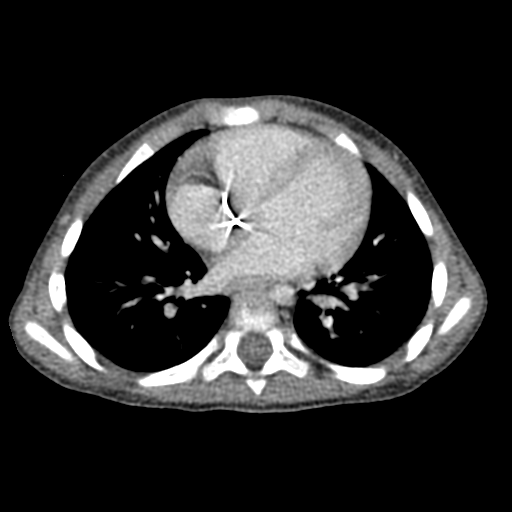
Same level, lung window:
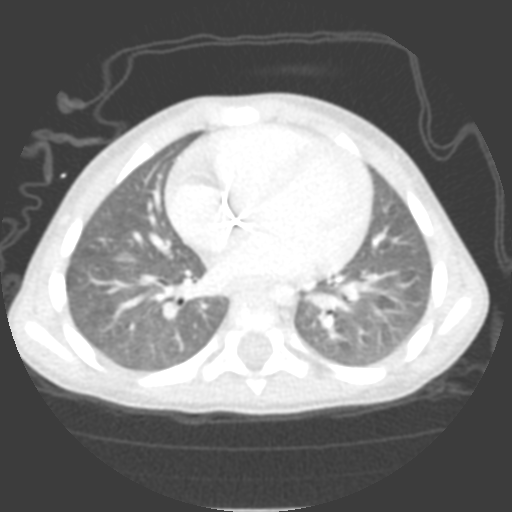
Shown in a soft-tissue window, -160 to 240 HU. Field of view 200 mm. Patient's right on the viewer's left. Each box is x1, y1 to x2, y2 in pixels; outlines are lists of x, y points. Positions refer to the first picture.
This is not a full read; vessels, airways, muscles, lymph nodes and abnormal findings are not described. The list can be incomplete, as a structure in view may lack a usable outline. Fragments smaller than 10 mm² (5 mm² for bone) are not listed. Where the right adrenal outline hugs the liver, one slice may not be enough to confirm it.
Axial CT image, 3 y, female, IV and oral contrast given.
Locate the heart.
Outline [260, 123, 289, 126, 319, 136, 349, 153, 365, 170, 371, 190, 367, 223, 359, 244, 338, 268, 323, 275, 299, 279, 250, 275, 212, 260, 184, 240, 174, 227, 165, 194, 170, 173, 181, 155, 210, 134, 234, 126].
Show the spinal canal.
Outline [252, 336, 262, 338, 266, 341, 269, 346, 269, 353, 266, 359, 262, 363, 257, 365, 251, 365, 246, 363, 239, 353, 240, 343, 244, 339].
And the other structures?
- Right lung: outline [197, 131, 201, 134, 175, 158, 162, 192, 156, 187, 152, 192, 153, 202, 149, 202, 147, 207, 159, 207, 163, 203, 172, 227, 199, 257, 205, 270, 200, 277, 193, 278, 191, 271, 186, 269, 183, 280, 177, 285, 163, 285, 149, 274, 142, 275, 139, 282, 159, 287, 151, 297, 160, 303, 163, 316, 168, 320, 176, 316, 179, 309, 176, 301, 180, 298, 187, 301, 224, 297, 229, 302, 227, 311, 209, 340, 185, 360, 162, 369, 130, 369, 93, 346, 76, 327, 68, 306, 66, 269, 84, 226, 102, 201, 157, 152] with a hole [151, 233, 171, 242, 167, 254, 153, 245, 149, 239] with a hole [137, 295, 143, 296, 138, 304, 115, 314, 122, 302]
- Left lung: outline [370, 168, 381, 175, 403, 200, 423, 236, 431, 261, 429, 297, 418, 323, 390, 353, 365, 365, 345, 365, 323, 356, 310, 346, 298, 333, 294, 315, 303, 294, 304, 299, 319, 310, 317, 318, 321, 326, 335, 340, 340, 336, 335, 330, 331, 311, 348, 312, 361, 294, 373, 292, 374, 284, 383, 277, 377, 273, 364, 273, 361, 281, 346, 281, 341, 273, 360, 247, 370, 223, 374, 194]; x1=315 y1=280 x2=335 y2=293
- Esophagus: x1=241 y1=278 x2=268 y2=292
- Skeleton: outline [29, 322, 41, 327, 63, 347, 70, 354, 70, 356, 68, 358, 64, 358, 37, 339, 32, 337, 26, 330, 26, 325]; x1=48 y1=273 x2=65 y2=309; x1=61 y1=221 x2=81 y2=255; x1=65 y1=325 x2=100 y2=369; outline [144, 144, 146, 144, 153, 151, 152, 153, 137, 164, 120, 180, 118, 180, 118, 177, 123, 168, 140, 147]; outline [213, 340, 215, 340, 216, 343, 215, 348, 206, 356, 197, 367, 195, 373, 190, 378, 181, 382, 163, 385, 146, 386, 142, 383, 144, 379, 153, 374, 178, 366, 191, 359]; outline [231, 332, 241, 332, 241, 335, 236, 346, 236, 355, 243, 364, 245, 371, 237, 372, 227, 369, 222, 371, 215, 377, 207, 379, 204, 375, 205, 367, 213, 362, 224, 350, 226, 346, 226, 337]; x1=224 y1=107 x2=257 y2=124; x1=247 y1=380 x2=265 y2=393; outline [274, 329, 278, 330, 281, 333, 283, 338, 282, 345, 297, 360, 305, 364, 305, 373, 301, 377, 285, 369, 278, 369, 271, 373, 264, 372, 264, 365, 273, 353, 273, 346, 267, 332]; x1=292 y1=335 x2=303 y2=349; outline [335, 366, 350, 368, 377, 368, 383, 371, 383, 375, 381, 378, 371, 383, 355, 384, 341, 379, 338, 376, 338, 372, 334, 368]; x1=336 y1=134 x2=356 y2=152; x1=407 y1=324 x2=431 y2=360; x1=408 y1=194 x2=432 y2=234; x1=432 y1=263 x2=447 y2=305; x1=440 y1=298 x2=469 y2=332
- Outer skin contour: outline [262, 94, 301, 96, 340, 108, 370, 124, 411, 161, 483, 283, 485, 311, 467, 346, 442, 371, 408, 393, 369, 403, 285, 413, 182, 411, 128, 405, 69, 389, 35, 369, 22, 354, 14, 337, 12, 310, 44, 235, 82, 173, 109, 146, 165, 110, 202, 98]